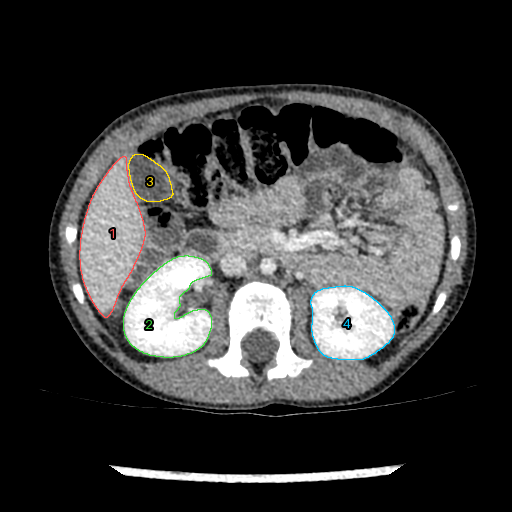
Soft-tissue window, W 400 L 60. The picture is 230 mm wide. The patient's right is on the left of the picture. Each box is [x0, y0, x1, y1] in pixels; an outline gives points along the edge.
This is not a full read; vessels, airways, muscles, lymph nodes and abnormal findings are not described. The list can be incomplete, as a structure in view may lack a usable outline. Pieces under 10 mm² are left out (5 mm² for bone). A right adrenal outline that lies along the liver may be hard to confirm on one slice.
Axial CT image, 5 y, female, contrast-enhanced.
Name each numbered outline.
1: liver
2: right kidney
3: gallbladder
4: left kidney
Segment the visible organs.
Spinal canal: [241, 328, 276, 362]
Liver: outline 122,156 126,157 128,181 143,220 145,236 112,311 104,317 92,302 82,279 80,238 92,195 108,170
Gallbladder: [128, 154, 173, 201]
Pancreas: [224, 228, 265, 254]
Duodenum: [182, 228, 230, 263]; outline 263,239 266,239 270,245 276,250 298,254 301,258 298,265 292,270 287,270 284,268 282,261 278,257 264,255 261,253 259,244 260,241
Small intestine: outline 355,143 400,145 419,170 427,188 437,194 444,219 444,238 437,280 426,296 408,295 396,305 388,306 353,283 328,284 313,289 304,272 298,270 302,262 300,251 310,247 383,259 390,256 387,243 373,245 363,235 367,230 393,233 402,229 393,219 376,214 376,199 386,186 383,176 379,176 371,187 350,189 321,213 280,229 267,232 257,227 225,228 210,216 209,211 219,203 263,192 310,158 337,144
Large intestine: [113, 298, 124, 317]; outline 141,203 163,203 176,211 184,221 185,233 179,242 180,252 155,267 136,288 130,290 126,288 126,283 138,262 147,238 146,224 140,208; outline 290,102 318,104 365,118 394,133 397,141 394,145 384,141 337,142 310,156 264,189 222,199 207,209 192,208 175,201 166,167 147,154 136,151 141,143 168,128 228,114 250,104 270,108; [392, 297, 427, 335]
Right kidney: outline 184,255 205,260 211,275 190,284 179,297 180,306 174,317 178,318 192,310 207,310 211,316 208,337 201,347 181,356 163,357 143,353 132,346 124,334 126,307 136,290 154,271 172,258
Left kidney: outline 344,285 355,287 371,296 388,312 394,324 394,334 389,342 363,359 327,357 318,350 312,336 312,295 322,288
Bones: [65, 227, 76, 242]; [73, 284, 83, 302]; outline 255,281 280,289 289,303 291,350 297,357 311,360 307,367 293,377 286,375 282,378 268,378 268,371 277,365 275,357 279,340 272,331 262,326 246,332 240,340 240,364 247,370 246,376 227,377 208,363 209,360 219,359 227,353 232,300 241,287; [434, 293, 445, 312]; [451, 236, 460, 259]
Skin surface: outline 274,84 332,85 372,92 411,108 435,128 457,161 473,205 476,243 469,287 455,316 430,348 398,380 371,399 335,407 269,407 242,412 181,407 147,395 123,381 93,355 73,328 56,295 50,274 49,236 54,208 68,176 88,146 110,123 129,110 181,92